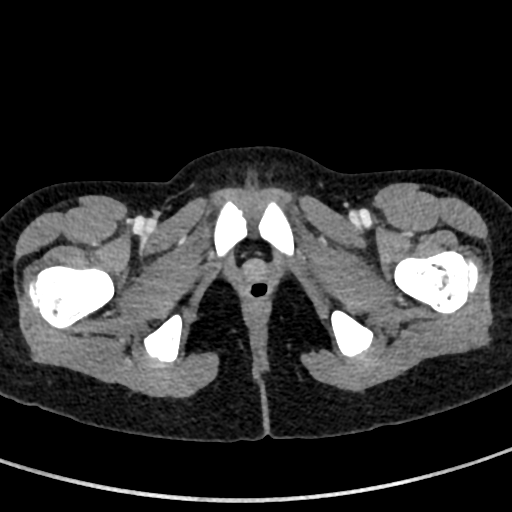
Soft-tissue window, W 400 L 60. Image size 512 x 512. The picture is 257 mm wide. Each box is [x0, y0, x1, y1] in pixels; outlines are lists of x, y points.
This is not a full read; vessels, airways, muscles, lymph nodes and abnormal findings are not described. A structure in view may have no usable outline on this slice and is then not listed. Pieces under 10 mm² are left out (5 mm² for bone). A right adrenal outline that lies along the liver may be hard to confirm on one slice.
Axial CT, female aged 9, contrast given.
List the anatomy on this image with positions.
- Right proximal femur: outline 51,266 64,266 76,270 102,270 109,276 114,294 103,305 70,325 55,326 39,314 32,301 29,288 32,277 40,270
- Rectum: [247, 279, 271, 298]
- Left proximal femur: outline 447,251 457,252 470,259 477,268 477,279 474,289 458,309 441,313 401,289 394,282 393,277 397,265 406,258 425,259
- Other bones: outline 175,315 178,315 181,318 181,332 177,355 175,359 170,362 160,361 157,358 150,356 146,350 144,340; outline 229,201 241,211 242,217 245,220 246,234 223,255 218,255 214,241 216,223 223,207; outline 271,202 274,202 281,210 291,230 293,238 293,252 290,255 280,251 260,234 258,227 259,223 266,208; outline 337,310 343,312 360,325 367,328 372,333 372,340 369,346 360,353 353,356 348,356 340,350 336,341 331,321 332,314
- Skin surface: outline 245,146 294,150 344,172 451,170 479,181 510,201 510,388 444,413 358,435 224,444 175,443 121,435 1,398 1,212 27,195 53,184 89,180 162,180 200,156